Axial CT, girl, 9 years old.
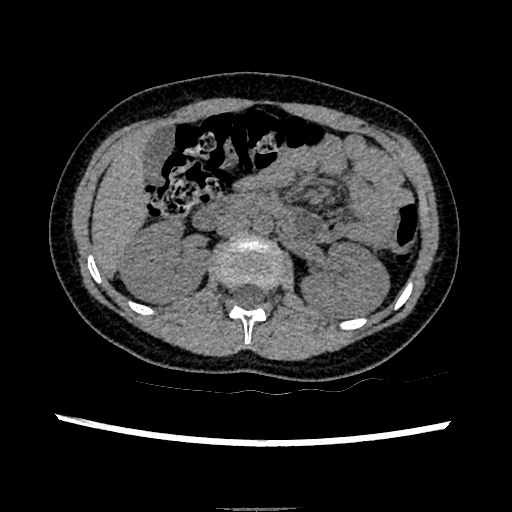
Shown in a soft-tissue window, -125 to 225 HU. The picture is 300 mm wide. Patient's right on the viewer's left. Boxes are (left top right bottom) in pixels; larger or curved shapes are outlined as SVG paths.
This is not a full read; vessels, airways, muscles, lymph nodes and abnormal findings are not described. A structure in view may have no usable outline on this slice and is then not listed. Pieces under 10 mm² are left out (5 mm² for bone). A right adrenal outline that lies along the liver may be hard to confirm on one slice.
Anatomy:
[{"structure": "spinal canal", "location": ["outline M245 282H252L257 284L263 292V300L256 307H242L235 300L236 289Z"]},
{"structure": "liver", "location": ["outline M151 127L153 129L144 141L138 158L143 183L144 217L126 242L110 277L102 269L94 249L92 222L96 197L114 158L134 137Z"]},
{"structure": "gallbladder", "location": ["outline M167 124L171 125L173 129L172 147L163 159L159 173L156 176L151 177L148 176L142 169L140 162L141 153L146 141L152 133L159 127Z"]},
{"structure": "duodenum", "location": ["outline M236 194L259 196L289 206L292 209L284 218L277 217L264 211H250L244 213H231L209 229H200L194 225L193 219L199 211L221 198Z"]},
{"structure": "small intestine", "location": ["outline M327 134H335L342 140L350 134L362 136L370 145L381 149L404 177L403 186L414 198L397 207L393 228L382 249L368 247L348 237L326 243H307L283 230V221L296 207L326 221L336 217L342 222H358L360 219L350 209L348 187L337 176L319 171L300 172L285 187L249 192L236 191L232 187L240 178L269 168L283 151L310 148L319 144Z"]},
{"structure": "large intestine", "location": ["outline M253 107L277 116H300L319 125L324 136L310 146L283 149L264 169L234 170L233 182L227 185L223 195L194 206L185 217L149 215L144 186L159 175L173 151L176 126L185 122L196 123L219 112H240Z", "outline M409 202H413L417 206L418 210V226L415 240V251L408 260L398 263L387 248V243L394 231L398 210L402 205Z"]},
{"structure": "right kidney", "location": ["outline M168 219H176L183 224V246L204 248L209 255L205 272L194 290L177 300L157 304L130 292L122 281L121 261L126 246L135 234L147 226Z"]},
{"structure": "left kidney", "location": ["outline M342 241L357 244L370 251L381 261L389 276V290L384 298L370 312L357 317H335L316 309L305 299L300 287L302 279L324 268L330 247Z"]},
{"structure": "bones", "location": ["(88 256 100 282)", "(129 302 152 314)", "outline M234 306H237L246 311L256 310L259 308H261L264 311L266 317L265 319L262 321L255 320L253 322L251 326V332L248 334V343H246L245 340L243 321L240 318H232L229 315Z", "(239 240 263 250)", "(341 318 365 329)", "(395 283 411 308)"]},
{"structure": "skin surface", "location": ["outline M227 72L301 76L384 102L415 123L443 167L459 223L457 265L451 286L426 325L403 348L369 371L335 381L303 383L252 373H191L159 367L100 335L78 313L58 279L48 236L50 209L66 163L85 134L111 108L137 92L179 80Z"]}]